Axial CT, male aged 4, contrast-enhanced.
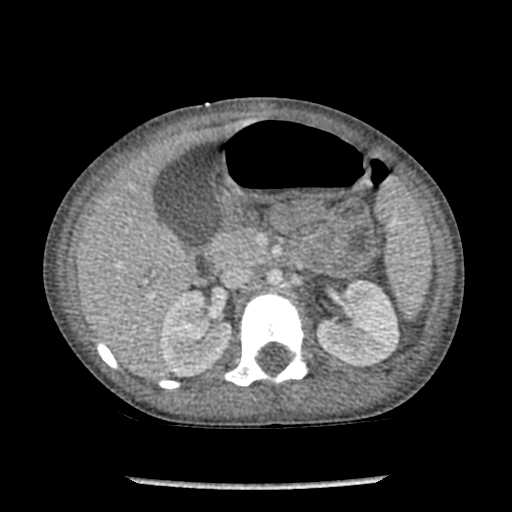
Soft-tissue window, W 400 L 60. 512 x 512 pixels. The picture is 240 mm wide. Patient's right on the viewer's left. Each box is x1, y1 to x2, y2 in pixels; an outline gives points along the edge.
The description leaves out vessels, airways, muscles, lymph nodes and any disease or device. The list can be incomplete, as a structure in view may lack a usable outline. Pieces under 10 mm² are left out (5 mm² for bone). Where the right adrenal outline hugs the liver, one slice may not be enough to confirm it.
Anatomy:
Vertebral canal: outline [269, 342, 278, 342, 283, 344, 287, 347, 290, 353, 289, 362, 277, 374, 265, 373, 254, 359, 259, 349]
Liver: outline [202, 131, 211, 131, 214, 136, 197, 139, 175, 151, 156, 171, 149, 186, 149, 204, 158, 227, 189, 257, 190, 282, 169, 301, 159, 323, 158, 350, 168, 372, 147, 377, 124, 365, 88, 319, 79, 284, 81, 240, 94, 207, 125, 174, 164, 144]
Gallbladder: outline [218, 140, 223, 144, 223, 152, 215, 164, 213, 182, 222, 205, 221, 225, 208, 242, 190, 247, 161, 224, 154, 208, 152, 190, 162, 170, 178, 154, 194, 144]
Spleen: outline [391, 175, 403, 181, 407, 187, 423, 216, 430, 239, 429, 283, 413, 319, 405, 316, 394, 293, 389, 277, 391, 238, 376, 210, 378, 196]
Stomach: outline [276, 116, 316, 124, 352, 141, 367, 156, 362, 182, 353, 190, 339, 195, 271, 199, 247, 197, 232, 188, 221, 169, 226, 154, 225, 139, 257, 120]
Pancreas: outline [254, 227, 259, 227, 264, 232, 269, 242, 269, 253, 266, 259, 256, 266, 240, 265, 219, 270, 218, 261, 210, 248, 212, 242, 224, 233]
Duodenum: outline [203, 247, 208, 250, 213, 257, 215, 262, 216, 277, 211, 282, 198, 286, 194, 284, 195, 261, 192, 252, 196, 249]
Right kidney: outline [192, 290, 198, 291, 205, 298, 206, 321, 213, 327, 228, 322, 232, 332, 225, 350, 211, 367, 181, 377, 169, 368, 164, 359, 162, 331, 171, 306, 177, 299]
Left kidney: outline [358, 281, 374, 284, 383, 292, 398, 323, 398, 338, 394, 350, 386, 357, 365, 366, 355, 365, 334, 356, 320, 342, 318, 331, 322, 320, 350, 322, 353, 319, 346, 291, 350, 284]
Bone: x1=98 y1=343 x2=116 y2=367; x1=160 y1=380 x2=178 y2=389; outline [266, 294, 280, 296, 295, 308, 303, 334, 300, 356, 306, 372, 300, 379, 290, 378, 276, 382, 274, 379, 296, 354, 283, 343, 273, 340, 261, 346, 254, 356, 255, 362, 267, 377, 255, 379, 245, 386, 238, 385, 226, 379, 225, 375, 234, 370, 240, 362, 242, 317, 247, 305, 254, 298]
Body surface (skin): outline [246, 97, 312, 102, 365, 122, 394, 141, 425, 169, 453, 213, 461, 239, 464, 266, 463, 299, 455, 333, 442, 361, 425, 384, 405, 402, 381, 415, 356, 423, 316, 427, 214, 429, 167, 423, 135, 409, 103, 385, 73, 352, 52, 316, 43, 280, 45, 243, 58, 206, 81, 172, 115, 140, 151, 118, 195, 104]